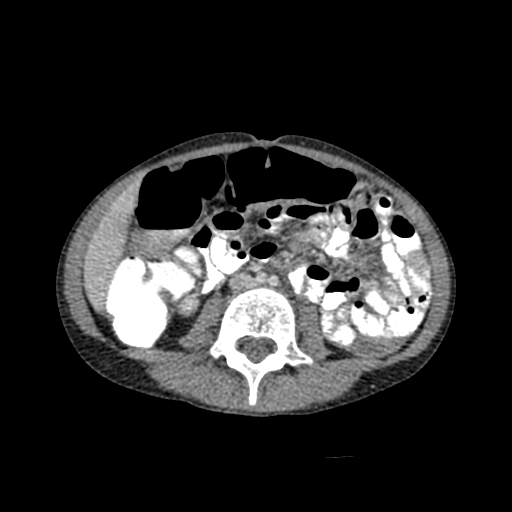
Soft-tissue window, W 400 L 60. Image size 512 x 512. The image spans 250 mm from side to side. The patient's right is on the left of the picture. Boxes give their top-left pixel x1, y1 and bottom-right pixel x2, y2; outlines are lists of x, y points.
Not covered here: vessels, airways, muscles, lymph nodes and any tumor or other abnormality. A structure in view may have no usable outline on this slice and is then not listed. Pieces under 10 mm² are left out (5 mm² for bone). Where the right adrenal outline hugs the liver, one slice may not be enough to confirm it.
Axial CT, 8-year-old female, with intravenous contrast.
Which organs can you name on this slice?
Liver, small intestine, large intestine and right kidney.
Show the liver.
Outline [138, 179, 139, 182, 122, 239, 121, 252, 109, 276, 102, 308, 98, 310, 85, 288, 85, 261, 88, 244, 110, 205]; about 7.3 cm² on this slice.
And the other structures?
Small intestine: outline [364, 180, 391, 197, 395, 206, 415, 225, 423, 241, 431, 270, 432, 294, 427, 311, 413, 333, 397, 336, 359, 334, 347, 347, 337, 347, 322, 333, 320, 309, 297, 295, 285, 279, 265, 267, 239, 269, 210, 293, 199, 292, 206, 276, 206, 266, 190, 238, 217, 206, 227, 207, 245, 218, 278, 205, 332, 207, 351, 200]; about 55.6 cm² on this slice
Large intestine: outline [266, 144, 287, 146, 347, 167, 357, 173, 359, 185, 348, 199, 338, 203, 285, 202, 250, 215, 240, 213, 216, 197, 187, 236, 187, 243, 201, 262, 197, 286, 174, 301, 163, 331, 150, 347, 135, 347, 121, 342, 106, 311, 106, 299, 124, 254, 136, 199, 146, 172, 154, 166, 185, 158]; x1=351 y1=337 x2=406 y2=358; about 50.9 cm² on this slice
Right kidney: x1=177 y1=294 x2=199 y2=314
Skeleton: outline [259, 288, 273, 290, 285, 298, 293, 314, 295, 344, 311, 362, 295, 365, 285, 362, 279, 369, 267, 371, 258, 382, 256, 400, 251, 405, 246, 376, 229, 366, 223, 354, 215, 357, 211, 348, 218, 339, 230, 302, 240, 294] with a hole [243, 335, 270, 337, 276, 342, 278, 349, 254, 364, 234, 349, 234, 341]
Outer skin contour: outline [222, 132, 244, 134, 266, 144, 296, 136, 327, 142, 375, 166, 423, 206, 447, 244, 456, 286, 453, 312, 445, 335, 430, 359, 416, 373, 374, 395, 326, 411, 253, 417, 213, 412, 128, 389, 103, 377, 82, 359, 66, 333, 56, 298, 58, 261, 75, 221, 90, 201, 122, 174, 178, 144]